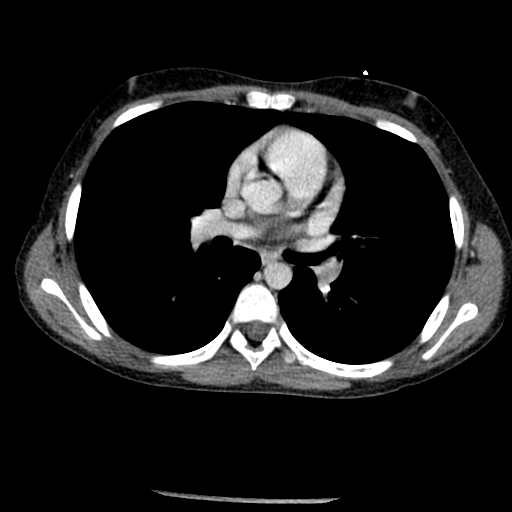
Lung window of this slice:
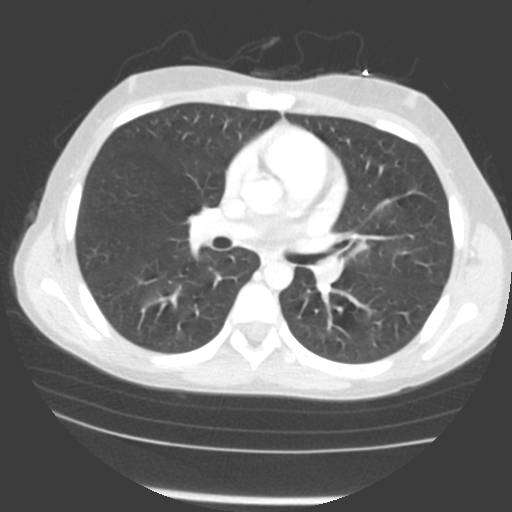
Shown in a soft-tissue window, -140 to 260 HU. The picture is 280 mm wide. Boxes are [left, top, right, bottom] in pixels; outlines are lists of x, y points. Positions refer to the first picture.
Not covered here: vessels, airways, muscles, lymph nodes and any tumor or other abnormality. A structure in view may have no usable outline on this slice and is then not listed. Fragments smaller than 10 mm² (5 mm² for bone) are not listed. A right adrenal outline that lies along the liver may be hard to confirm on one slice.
Transverse CT slice, 8 y, female, IV and oral contrast given.
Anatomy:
Vertebral canal at [246, 321, 265, 341]. The right lung is at outline 184,102 276,110 283,116 232,159 225,172 225,189 219,204 204,207 188,219 189,245 194,254 202,245 210,246 217,236 224,236 232,246 253,251 259,257 259,266 237,293 223,326 212,339 190,351 160,353 134,344 108,322 80,272 74,234 84,179 109,135 139,116. The left lung is at outline 286,112 349,118 417,145 431,163 447,197 453,237 453,261 447,282 418,333 399,350 381,359 367,363 343,363 318,355 292,334 280,309 278,295 292,281 296,266 285,257 287,252 327,252 346,238 351,243 357,241 354,254 368,247 368,239 383,238 333,230 348,189 344,170 328,146 310,131 289,122 with a hole 346,246 348,248 341,254 345,258 344,267 331,284 335,291 328,295 326,304 315,286 313,273 306,266 with a hole 341,291 353,296 361,305 357,306. The heart is at outline 281,126 301,130 321,142 335,159 344,182 335,216 322,234 298,247 263,248 246,243 232,230 225,211 226,189 230,168 236,158 268,132. Esophagus at [261, 250, 281, 262]. The bone is at outline 45,278 54,281 58,285 65,298 75,312 87,325 100,336 99,339 92,338 87,334 67,304 62,299 57,295 49,293 43,289 41,283; outline 77,186 79,186 80,188 79,202 73,231 71,236 68,237 65,229 66,211 70,196; outline 81,286 84,287 89,293 101,314 105,322 108,335 102,333 95,326 85,310 80,297; outline 153,103 157,103 158,105 152,109 140,113 134,117 115,125 116,120 129,109 139,105; outline 227,322 230,326 230,329 218,348 209,358 194,364 177,365 161,364 156,360 157,358 162,356 174,356 192,352 205,346 211,342 224,329; outline 272,329 277,334 279,345 274,346 255,367 255,369 252,369 251,363 240,351 233,346 231,338 233,334 237,331 242,335 246,341 244,346 246,349 252,352 260,352 264,349 262,342; [233, 285, 276, 321]; [250, 92, 293, 109]; outline 283,324 300,345 320,358 346,365 368,365 379,362 388,362 389,365 383,371 368,377 339,376 317,369 303,363 288,345 280,334 280,329; [377, 122, 415, 141]; outline 445,297 447,298 448,303 446,312 433,334 424,341 422,339 424,326 436,306; outline 466,303 474,304 477,308 477,313 471,319 458,324 447,335 437,349 428,358 424,358 423,355 437,343 454,321 460,308; [450, 198, 463, 245]. The body surface (skin) is at outline 180,67 211,68 273,81 357,76 390,82 428,99 456,132 510,226 510,299 492,339 455,367 421,383 371,397 330,399 196,391 140,383 94,365 46,335 29,317 20,301 15,265 52,172 81,124 112,90 139,74.